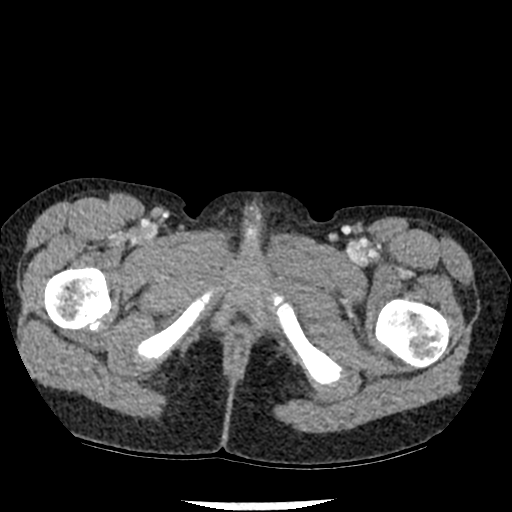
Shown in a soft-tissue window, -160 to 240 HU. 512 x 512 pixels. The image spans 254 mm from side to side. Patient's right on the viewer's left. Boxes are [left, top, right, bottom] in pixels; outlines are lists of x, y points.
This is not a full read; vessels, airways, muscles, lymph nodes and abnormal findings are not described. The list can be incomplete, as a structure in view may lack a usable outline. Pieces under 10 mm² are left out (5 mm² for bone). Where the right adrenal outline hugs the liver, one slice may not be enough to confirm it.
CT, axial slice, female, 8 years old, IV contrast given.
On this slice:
Right proximal femur: outline 92,268 99,270 105,279 110,308 100,318 100,324 95,329 88,325 78,328 59,326 51,319 46,310 45,288 48,281 56,274 66,270
Left proximal femur: outline 395,299 429,306 444,318 448,328 447,343 444,351 432,363 420,368 415,367 376,337 375,328 380,311
Other bones: outline 208,293 208,300 204,303 203,308 193,322 180,337 161,355 148,358 138,352 138,347 144,340 170,326 192,303 201,299 205,294; outline 284,304 287,304 292,309 306,339 316,349 325,354 340,367 339,377 336,380 329,383 321,383 310,374 280,322 277,311
Outer skin contour: outline 77,178 107,178 160,188 192,208 201,207 223,194 245,190 288,194 319,216 354,206 429,208 459,220 487,244 510,272 510,300 489,358 465,401 435,435 409,449 347,463 284,465 221,453 147,454 93,443 70,430 40,392 22,359 1,300 1,223 41,191